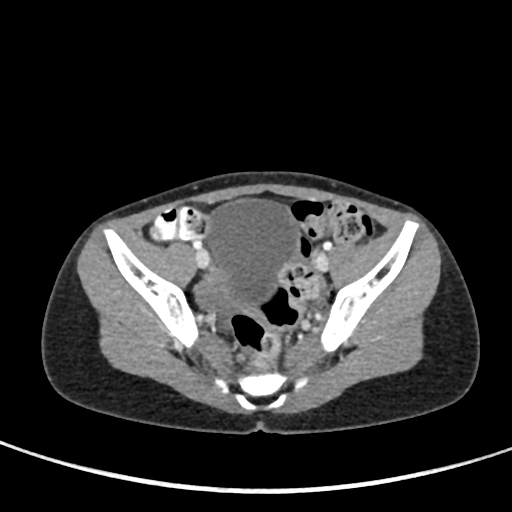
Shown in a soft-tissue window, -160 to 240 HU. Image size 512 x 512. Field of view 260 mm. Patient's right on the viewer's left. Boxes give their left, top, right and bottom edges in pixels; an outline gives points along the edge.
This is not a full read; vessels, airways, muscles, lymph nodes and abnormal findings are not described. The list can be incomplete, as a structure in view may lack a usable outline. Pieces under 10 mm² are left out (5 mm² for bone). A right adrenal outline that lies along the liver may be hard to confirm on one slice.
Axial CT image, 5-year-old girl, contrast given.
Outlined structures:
| Structure | Location |
|---|---|
| Large intestine | left=148, top=206, right=207, bottom=240; outline (298, 198) (353, 202) (371, 217) (374, 232) (371, 237) (350, 243) (336, 243) (331, 235) (317, 239) (311, 249) (310, 263) (321, 279) (319, 294) (306, 302) (294, 327) (275, 330) (263, 322) (256, 309) (271, 295) (278, 276) (298, 249) (300, 229) (290, 210) (290, 204) |
| Gonad (ovary) | left=195, top=277, right=223, bottom=311 |
| Urinary bladder | outline (252, 198) (272, 200) (284, 206) (296, 225) (297, 243) (269, 294) (258, 303) (242, 306) (230, 297) (224, 273) (208, 242) (207, 227) (212, 213) (220, 206) |
| Rectum | left=230, top=312, right=280, bottom=369 |
| Bones | outline (108, 229) (112, 230) (150, 271) (182, 291) (197, 330) (197, 336) (189, 346) (170, 333) (155, 310) (122, 275) (104, 232); left=216, top=379, right=227, bottom=392; left=236, top=395, right=254, bottom=409; left=240, top=374, right=285, bottom=395; left=270, top=395, right=285, bottom=407; outline (407, 221) (415, 222) (418, 226) (401, 269) (368, 306) (346, 339) (335, 349) (327, 350) (321, 336) (338, 292) (363, 277) (379, 263) (396, 241) |
| Skin surface | outline (240, 171) (294, 171) (342, 180) (403, 202) (418, 210) (434, 225) (461, 271) (479, 331) (477, 371) (470, 387) (457, 401) (421, 419) (376, 429) (307, 437) (266, 433) (224, 437) (115, 421) (74, 405) (56, 391) (42, 361) (42, 325) (58, 272) (82, 232) (95, 219) (124, 204) (200, 178) |